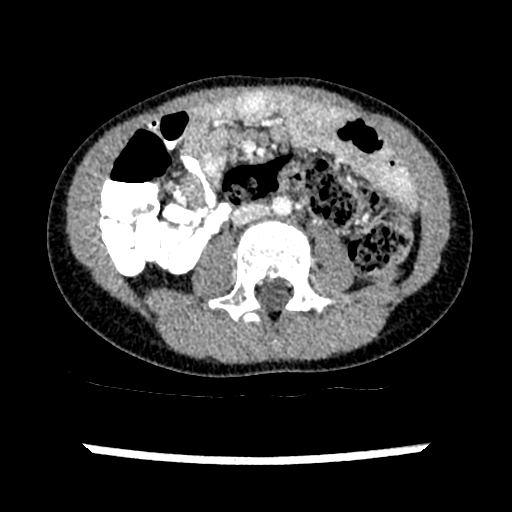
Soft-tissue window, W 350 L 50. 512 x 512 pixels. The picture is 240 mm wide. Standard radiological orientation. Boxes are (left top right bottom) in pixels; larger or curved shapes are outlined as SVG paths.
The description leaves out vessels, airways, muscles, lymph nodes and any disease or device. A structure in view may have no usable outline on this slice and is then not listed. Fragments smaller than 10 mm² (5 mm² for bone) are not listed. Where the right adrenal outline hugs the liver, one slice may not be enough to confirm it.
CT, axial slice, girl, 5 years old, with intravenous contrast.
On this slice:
Small intestine: outline M259 87L279 88L342 106L371 122L395 148L413 177L419 196L415 222L396 210L372 184L350 173L330 155L315 153L305 156L281 143L265 146L245 138L239 142L238 160L227 165L218 178L219 193L231 208V213L209 238L190 271L174 274L159 266L161 224L152 212L137 214L133 247H105L98 221L100 191L114 156L129 135L158 115Z. Large intestine at outline M141 213H150L157 218L159 222V248L157 256L153 260H145L144 265L139 272L128 276L118 271L107 250L110 246H120L131 249L136 247L134 237L135 225L137 217Z; outline M286 153H295L303 159L316 156L330 159L349 176L373 188L411 225L413 245L391 279L369 282L357 278L350 268L341 237L309 217L300 201L292 195L283 193L238 207L226 201L220 189L221 177L226 170L245 161Z. Bones at outline M265 222L285 224L305 237L309 246L307 282L316 294L326 300L324 306L302 311L290 309L288 303L293 296V286L281 276L268 274L253 289L257 301L254 320L235 318L223 308L211 305L213 300L234 288L238 265L236 253L243 235L250 228Z. The skin surface is at outline M220 75L311 77L353 88L405 115L441 149L455 170L467 199L472 246L460 291L447 311L423 334L383 357L345 369L204 377L166 369L119 349L92 330L73 311L56 283L47 248L50 202L67 162L88 136L127 108L187 82Z.